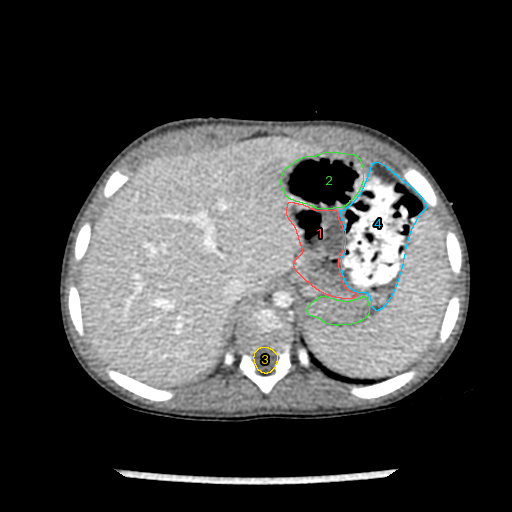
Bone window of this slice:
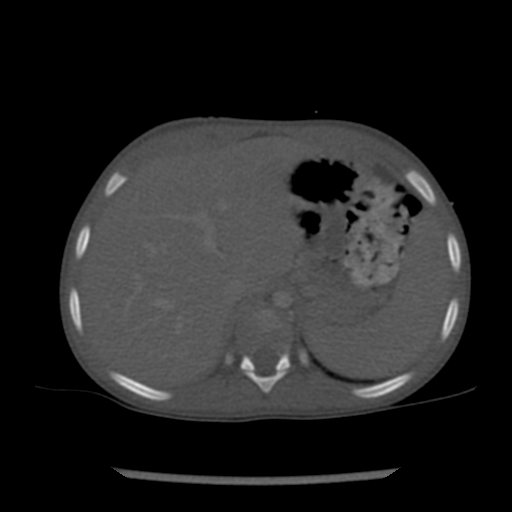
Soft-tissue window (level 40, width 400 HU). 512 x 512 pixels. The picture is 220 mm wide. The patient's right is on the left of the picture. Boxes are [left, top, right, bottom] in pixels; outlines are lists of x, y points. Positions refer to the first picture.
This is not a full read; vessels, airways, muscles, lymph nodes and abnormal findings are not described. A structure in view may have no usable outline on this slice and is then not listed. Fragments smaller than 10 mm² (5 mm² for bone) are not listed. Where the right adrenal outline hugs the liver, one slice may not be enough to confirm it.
Axial CT image, boy, younger than 2 years, with intravenous contrast.
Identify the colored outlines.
1: small intestine
2: stomach
3: spinal canal
4: large intestine
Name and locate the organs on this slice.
| Organ or tissue | Where |
|---|---|
| Liver | outline 264,137 284,137 325,148 298,156 274,179 285,199 284,215 299,249 292,257 289,271 277,276 267,291 247,293 232,305 227,313 219,356 214,367 204,376 179,385 156,386 115,370 100,356 90,340 80,300 81,267 98,218 136,172 157,157 214,151 |
| Spinal canal | [253, 347, 277, 373] |
| Stomach | outline 323,152 354,154 361,161 363,167 361,187 354,198 342,207 316,208 288,198 282,190 280,179 286,167 299,158 315,156; [306, 296, 369, 325] |
| Small intestine | outline 288,202 303,204 315,210 337,211 343,229 343,250 338,259 339,272 344,285 357,294 354,297 341,298 325,294 295,270 293,263 302,249 296,230 286,215 |
| Spleen | outline 425,211 432,213 439,223 450,270 447,303 427,346 411,365 396,373 366,376 330,367 307,343 302,330 303,321 311,319 326,327 342,328 373,320 398,287 410,237 |
| Large intestine | outline 374,162 385,165 411,186 427,206 409,234 395,289 387,303 378,310 371,306 367,293 354,291 344,281 341,257 345,251 345,231 339,211 360,193 |
| Bones | [68, 287, 82, 334]; [75, 224, 90, 259]; [104, 171, 127, 196]; outline 111,371 117,372 157,390 169,392 171,396 166,400 159,401 142,397 118,384 111,378 109,374; [225, 352, 233, 364]; outline 286,351 288,354 290,366 286,373 272,386 268,392 263,391 240,368 242,358 246,355 250,358 253,363 255,368 254,373 256,375 262,377 271,376 276,372 275,366 280,358 280,354; [300, 351, 307, 363]; outline 410,372 412,372 413,374 408,381 393,391 384,395 374,398 363,398 355,395 352,392 354,388 372,386 394,378 396,376; [405, 170, 436, 205]; [440, 298, 459, 341]; [446, 233, 461, 272] |
| Skin surface | outline 203,117 356,123 394,139 428,170 450,203 463,233 469,261 469,299 465,322 455,347 422,386 390,406 354,415 204,421 166,417 135,409 88,374 66,336 60,303 62,261 76,216 101,174 130,143 163,124 |